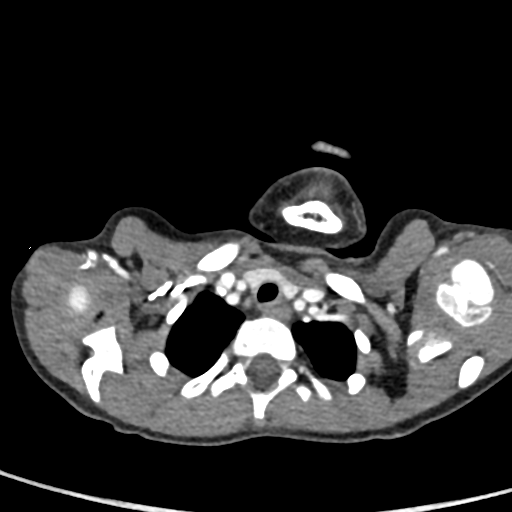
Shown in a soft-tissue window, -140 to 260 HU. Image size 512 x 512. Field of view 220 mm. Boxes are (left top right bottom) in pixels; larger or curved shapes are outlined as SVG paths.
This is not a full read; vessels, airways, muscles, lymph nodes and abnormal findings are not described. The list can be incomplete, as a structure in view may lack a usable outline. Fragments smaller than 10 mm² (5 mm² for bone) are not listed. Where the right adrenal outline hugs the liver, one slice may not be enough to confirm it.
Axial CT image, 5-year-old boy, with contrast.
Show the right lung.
Outline M203 292L220 298L243 318L212 364L202 373L191 375L170 360L166 349L174 325Z.
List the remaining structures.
Spinal canal: outline M259 356H269L273 358L278 366L277 377L275 380L265 386H260L253 382L249 374V368L252 362Z
Esophagus: (263 305 292 319)
Left lung: outline M299 322L305 324L310 322H338L349 330L355 343V364L353 371L347 377L333 379L321 375L316 370L308 354L293 334L292 329Z
Skeleton: (70 288 86 310); outline M112 326L114 328L115 339L121 351L122 371L119 373L107 369L101 374L98 384L99 400L95 401L86 387L81 371L85 361L94 354V350L84 343L83 339L94 332Z; (150 352 168 376); (166 302 186 323); outline M223 354H225L227 357L225 365L214 376L204 390L199 394L189 398L182 395L181 391L183 387L190 380L208 371Z; outline M226 244L237 245V253L227 265L221 269L211 271H206L198 268V263L202 258L210 252Z; outline M238 363H240L243 366L246 382L244 384L236 382L231 387L224 389L214 396L211 390L213 383L228 373Z; outline M261 318L276 320L288 329L295 350L294 356L290 360L278 359L265 351L258 352L252 356L238 354L234 351V343L243 324L247 321L258 320Z; outline M284 366L288 369H291L295 373L296 378L277 392L268 401L263 411V417H255L253 399L251 395L267 394L273 391L279 384L278 380L284 371Z; outline M309 201H319L325 204L340 220L341 227L335 232L328 233L294 225L286 220L282 213L285 208L289 206H298Z; (296 386 310 401); (312 378 330 399); outline M331 273L339 274L353 280L360 289L364 300L360 302L349 299L334 290L326 280V276Z; (348 373 364 394); (355 330 370 353); (408 330 422 344); (418 340 451 362); outline M464 260L474 261L483 269L493 291L491 301L488 304L490 307L488 316L478 323L466 326L447 313L437 301L438 287L441 284L451 286L454 283L452 270Z; (459 356 483 387)
Outer skin contour: outline M315 162L332 164L344 173L369 221L375 226L398 213L422 210L457 222L510 228V377L452 413L400 437L351 444L262 437L218 446L176 448L123 433L80 412L50 388L31 367L15 332L11 290L18 272L37 249L52 242L89 236L115 214L128 208L151 210L188 230L233 228L247 219L255 202L271 184Z